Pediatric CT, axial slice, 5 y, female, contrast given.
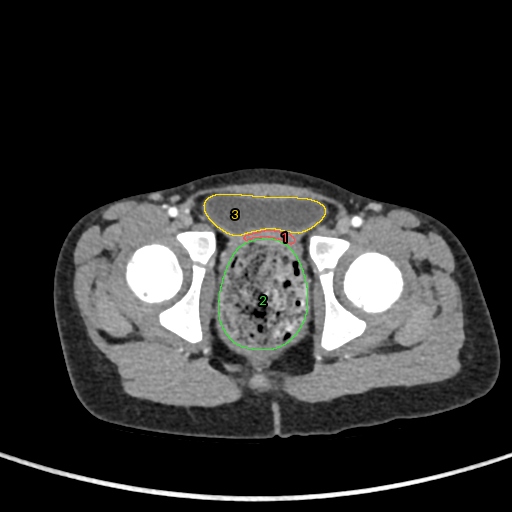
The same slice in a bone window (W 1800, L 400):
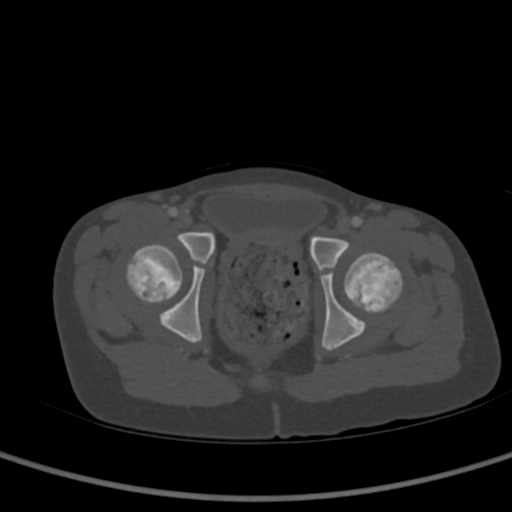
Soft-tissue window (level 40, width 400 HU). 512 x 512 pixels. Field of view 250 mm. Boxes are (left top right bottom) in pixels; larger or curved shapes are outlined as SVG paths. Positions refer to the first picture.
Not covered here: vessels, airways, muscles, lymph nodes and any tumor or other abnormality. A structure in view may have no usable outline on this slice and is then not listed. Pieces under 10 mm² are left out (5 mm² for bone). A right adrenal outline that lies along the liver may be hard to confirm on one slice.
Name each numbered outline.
1: uterus and cervix
2: rectum
3: urinary bladder
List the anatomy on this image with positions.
Urinary bladder: outline M215 194L307 198L322 204L325 214L314 226L298 233L266 228L232 235L217 227L204 211L205 200Z
Rectum: outline M262 238L279 240L293 251L307 287V310L301 327L288 342L273 349H252L236 344L222 328L218 313L220 286L230 258L245 242Z
Uterus and cervix: (243 230 294 244)
Right proximal femur: outline M150 245H159L169 249L177 260L182 275L181 285L177 292L161 301H146L142 299L131 289L126 278L127 264L135 251Z
Left proximal femur: outline M366 253H379L386 256L392 261L401 275L403 283L401 292L393 303L382 311L369 312L362 309L347 296L344 290L343 283L346 272L358 256Z
Other bones: outline M194 265L204 268L205 271L201 281L198 299L201 339L196 342H191L163 326L160 323L159 315L172 307L188 292L192 284V267Z; (177 231 215 264); (310 236 349 271); outline M329 272L333 273L332 289L337 302L344 309L365 323L363 331L358 336L330 350L326 349L321 344L325 321V297L320 280V276L322 274Z
Outer skin contour: outline M245 168L302 172L376 200L418 210L445 225L471 260L495 329L499 370L489 390L466 405L435 415L334 434L272 439H213L154 433L115 425L92 414L78 398L70 381L54 312V274L68 233L86 214L110 202Z